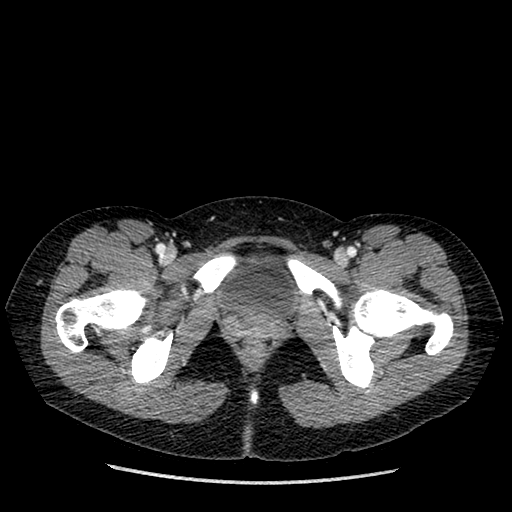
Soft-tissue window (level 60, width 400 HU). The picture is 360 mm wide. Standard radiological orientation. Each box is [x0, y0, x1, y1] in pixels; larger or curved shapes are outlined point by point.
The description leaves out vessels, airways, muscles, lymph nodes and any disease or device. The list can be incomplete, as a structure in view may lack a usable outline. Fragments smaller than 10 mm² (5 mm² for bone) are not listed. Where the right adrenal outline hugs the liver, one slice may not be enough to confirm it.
Axial CT image, female, 16 years old, IV and oral contrast given.
Structures:
Right proximal femur at outline 117,290 130,290 144,299 145,303 139,316 131,324 118,328 104,327 92,321 87,322 82,327 87,341 85,347 79,351 68,348 58,332 56,320 58,310 68,302 85,300; 15.2 cm². The urinary bladder is at outline 260,254 279,260 295,284 297,303 289,316 268,317 238,313 225,310 218,304 216,295 226,277 243,260; 19.4 cm². Rectum: [242, 339, 265, 365]; 2.5 cm². The left proximal femur is at outline 376,291 384,291 407,298 437,318 446,314 451,322 451,332 445,345 433,354 429,354 425,350 426,344 436,331 436,327 432,323 416,323 390,335 370,334 361,329 356,320 356,305 363,296; 15.3 cm². The other bones are at [130, 334, 173, 383]; outline 224,255 230,256 233,259 233,265 216,288 207,293 204,291 202,284 195,277 195,275 197,271 206,262; [251, 393, 257, 402]; outline 291,260 299,260 320,273 330,281 335,288 338,301 336,302 326,292 317,287 310,293 303,293 298,287 294,275 290,269 289,262; [332, 324, 373, 387]. Skin surface at outline 240,196 294,200 344,220 368,214 417,216 445,227 458,237 483,268 501,311 501,324 493,349 467,398 450,412 403,437 362,451 313,461 193,459 168,455 98,431 50,405 22,359 7,307 14,283 40,240 62,221 93,208 134,206 164,216 175,216 209,202.